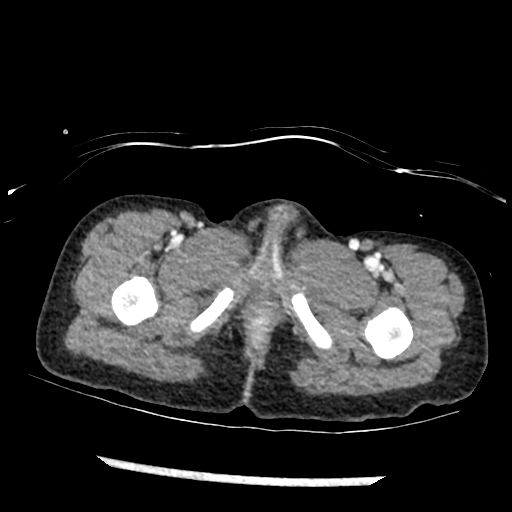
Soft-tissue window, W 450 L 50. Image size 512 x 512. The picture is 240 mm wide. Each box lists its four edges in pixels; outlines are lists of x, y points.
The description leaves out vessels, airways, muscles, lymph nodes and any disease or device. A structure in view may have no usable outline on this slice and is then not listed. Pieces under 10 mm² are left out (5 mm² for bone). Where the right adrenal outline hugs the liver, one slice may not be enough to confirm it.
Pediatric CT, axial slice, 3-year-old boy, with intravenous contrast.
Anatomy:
| Label | Position |
|---|---|
| Right proximal femur | left=112, top=276, right=157, bottom=325 |
| Left proximal femur | left=365, top=307, right=413, bottom=358 |
| Other bones | outline (227, 287) (232, 291) (227, 306) (209, 325) (200, 331) (193, 331) (190, 328) (190, 324) (192, 321) (213, 302) (222, 290); outline (297, 293) (303, 294) (311, 313) (328, 333) (331, 339) (331, 345) (328, 348) (323, 348) (316, 345) (293, 309) (291, 299) |
| Skin surface | outline (138, 194) (185, 200) (215, 218) (228, 217) (257, 202) (286, 200) (300, 205) (326, 227) (341, 234) (391, 231) (447, 244) (467, 260) (481, 288) (488, 339) (487, 357) (481, 374) (471, 390) (453, 403) (423, 408) (394, 419) (361, 423) (271, 420) (245, 411) (219, 414) (181, 411) (85, 387) (55, 376) (40, 360) (36, 331) (60, 252) (76, 225) (95, 207) (113, 198) |